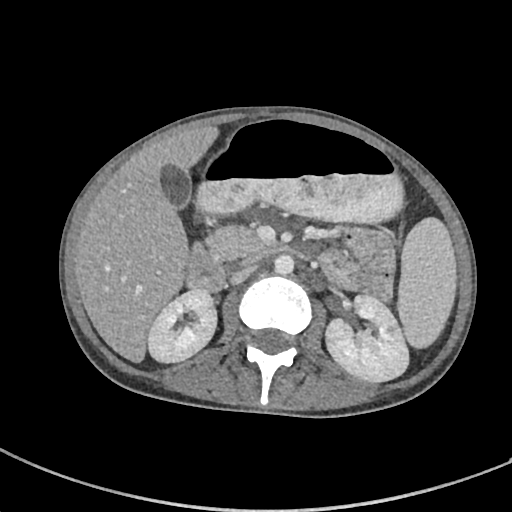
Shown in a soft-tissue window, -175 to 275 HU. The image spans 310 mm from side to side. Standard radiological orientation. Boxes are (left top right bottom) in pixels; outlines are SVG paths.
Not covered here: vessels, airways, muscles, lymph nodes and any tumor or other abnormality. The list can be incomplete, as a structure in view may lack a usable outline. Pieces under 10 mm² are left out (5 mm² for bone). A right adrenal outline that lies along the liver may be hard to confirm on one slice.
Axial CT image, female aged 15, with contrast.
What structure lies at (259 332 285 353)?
Vertebral canal.
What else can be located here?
- Liver: outline M208 126L216 127L218 134L190 166L173 158L163 159L156 165L157 191L181 223L188 254L181 285L152 317L145 334L143 358L135 362L104 339L85 306L76 271L80 227L96 194L123 162L162 139Z
- Gallbladder: (157 161 191 209)
- Spleen: outline M429 216L439 219L449 235L455 261V294L449 317L438 337L430 345L417 348L406 338L397 299L406 235L416 223Z
- Stomach: outline M268 118H291L338 128L381 148L397 166L404 181L405 204L401 213L377 224L335 223L304 217L255 200L231 217L209 215L202 221L193 222L192 197L208 161L227 145L241 125Z
- Pancreas: (205 225 265 262)
- Duodenum: (185 240 225 292); outline M278 246H287L293 248L307 255L310 259L308 261H305L287 252L279 251L262 260L247 265L241 264L243 260L251 256Z
- Small bowel: outline M350 226L382 231L391 240L395 267L393 294L389 301L370 293L337 287L322 269L318 260L320 254L329 247L340 250L343 247L344 232Z
- Right kidney: outline M194 289L205 290L215 308L216 324L209 341L196 353L180 361L161 362L154 359L148 350L147 343L154 320L174 299Z
- Left kidney: outline M358 295L378 299L393 314L401 328L408 364L397 377L380 383L364 381L344 370L328 351L325 332L332 319L341 318L356 330H361L370 323L359 317L354 310V299Z
- Bone: outline M276 276L300 286L309 301L311 318L308 324L296 334H290L276 327L254 329L249 327L240 316V304L247 290L264 278Z; outline M248 346L254 347L268 355H275L290 348H294L296 351L292 359V362L289 366L282 364L273 373L267 391V402L265 404H263L260 401L262 393L261 370L255 361L251 362L247 358Z
- Body surface (skin): outline M242 106L309 108L351 120L412 156L439 182L457 207L475 257L477 288L473 315L454 361L422 393L392 407L341 417H294L208 409L156 399L126 389L102 373L80 347L64 310L58 276L62 232L80 192L110 159L151 132L193 114Z